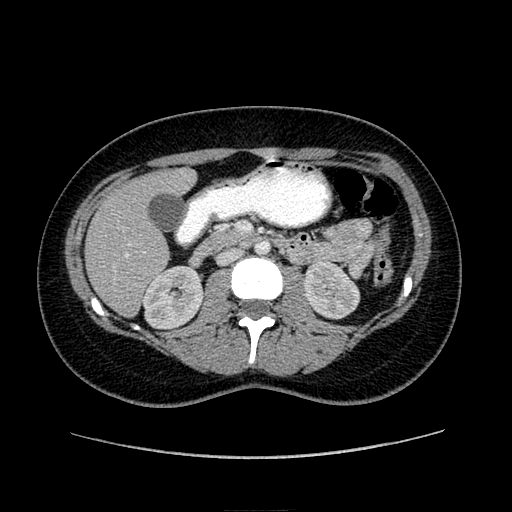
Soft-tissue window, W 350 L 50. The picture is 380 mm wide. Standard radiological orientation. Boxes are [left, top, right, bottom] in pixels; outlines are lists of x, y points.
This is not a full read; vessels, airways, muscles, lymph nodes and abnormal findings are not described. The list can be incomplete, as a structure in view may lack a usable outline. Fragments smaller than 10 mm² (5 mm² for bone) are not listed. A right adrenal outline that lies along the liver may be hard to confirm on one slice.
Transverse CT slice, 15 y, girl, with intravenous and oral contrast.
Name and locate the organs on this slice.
[{"structure": "liver", "location": ["outline 182,167 192,168 197,173 197,181 186,193 179,196 157,191 145,203 145,212 162,233 169,256 165,267 144,288 138,312 132,317 125,317 109,307 92,287 85,260 88,227 105,197 116,186 150,172"]},
{"structure": "right kidney", "location": ["outline 175,266 187,266 195,271 202,288 202,300 196,312 185,323 170,329 155,328 145,319 144,294 149,284 159,274"]},
{"structure": "gallbladder", "location": ["[147, 193, 185, 231]"]},
{"structure": "stomach", "location": ["outline 274,158 308,162 322,172 333,197 331,207 322,218 299,227 283,227 261,215 249,213 233,219 213,219 188,247 176,241 175,230 195,194 212,184 242,180 263,162"]},
{"structure": "duodenum", "location": ["outline 232,229 281,235 286,235 295,230 304,230 311,239 311,251 305,263 294,264 286,261 282,257 280,247 277,244 265,239 252,239 224,245 206,257 198,267 196,268 191,265 190,259 193,253 206,239 218,232"]},
{"structure": "left kidney", "location": ["[305, 260, 359, 319]"]},
{"structure": "small intestine", "location": ["[312, 218, 374, 278]"]},
{"structure": "large intestine", "location": ["outline 337,166 379,174 393,186 399,196 399,204 389,221 392,278 383,288 378,288 374,283 373,261 376,248 374,224 368,217 352,216 343,208 331,180 331,172"]},
{"structure": "bones", "location": ["[92, 298, 103, 314]", "[231, 258, 282, 299]", "outline 264,316 271,318 274,322 272,325 265,327 261,331 255,347 254,360 250,363 250,333 245,325 242,326 239,324 239,321 244,317 248,317 255,321", "[404, 278, 411, 295]"]},
{"structure": "skin surface", "location": ["outline 234,106 315,108 371,122 405,143 437,183 451,212 459,241 459,304 442,349 424,372 403,389 376,401 355,405 321,403 281,391 250,388 178,407 145,407 117,399 90,386 74,374 56,352 42,320 36,272 44,228 67,183 94,153 142,124 185,112"]}]